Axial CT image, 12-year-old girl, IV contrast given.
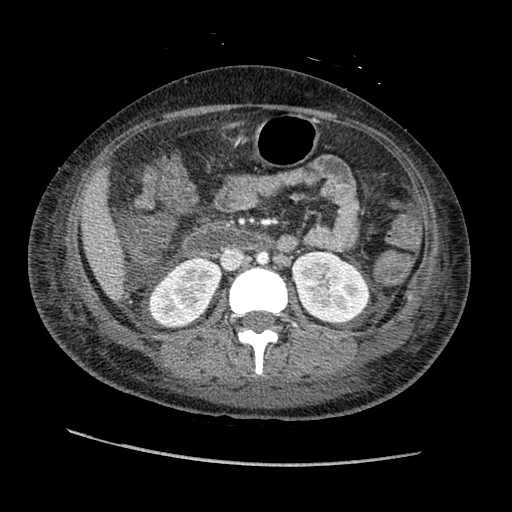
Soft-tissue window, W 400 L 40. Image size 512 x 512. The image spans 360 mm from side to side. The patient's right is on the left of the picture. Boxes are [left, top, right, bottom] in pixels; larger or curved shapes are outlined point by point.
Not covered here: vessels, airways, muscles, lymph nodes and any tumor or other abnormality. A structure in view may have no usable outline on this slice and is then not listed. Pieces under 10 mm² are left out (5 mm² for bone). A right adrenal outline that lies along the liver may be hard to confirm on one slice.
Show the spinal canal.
At [243, 310, 271, 331].
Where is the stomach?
Outline 280,114 304,116 317,127 318,136 314,148 304,159 296,164 268,164 261,158 256,149 258,132 264,121 271,116; about 13.1 cm² on this slice.
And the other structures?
Liver: outline 102,164 107,167 106,204 117,235 123,266 122,291 117,299 107,293 94,273 83,247 80,231 82,199 90,178; about 17.7 cm² on this slice
Duodenum: [182, 227, 275, 259]; about 10.0 cm² on this slice
Small intestine: [133, 164, 158, 209]; outline 323,155 341,159 351,169 355,179 358,233 354,246 348,250 331,251 304,243 304,235 312,226 324,225 329,228 336,211 335,206 315,186 289,187 257,205 233,212 223,212 215,206 216,195 230,174 277,174 303,166; [278, 233, 298, 252]; about 35.5 cm² on this slice
Large intestine: outline 171,150 179,155 187,170 195,190 196,204 190,212 179,216 170,241 155,259 147,262 138,261 130,253 124,238 123,215 128,206 140,213 148,213 156,207 161,182 161,168 156,158; outline 398,202 412,202 417,206 421,218 421,240 417,257 407,276 398,283 384,284 374,276 373,265 378,255 386,249 383,239 384,234 398,211 393,204; about 34.2 cm² on this slice
Right kidney: outline 193,258 205,258 219,266 220,276 217,284 207,306 200,315 181,325 164,325 155,320 150,312 149,301 152,293 176,266; about 16.9 cm² on this slice
Left kidney: outline 320,251 334,254 355,267 368,288 368,296 363,307 349,321 343,323 324,321 311,314 299,297 292,276 292,266 302,255; about 20.4 cm² on this slice
Skeleton: [229, 268, 287, 315]; outline 250,329 257,334 268,329 275,332 277,336 277,339 274,342 269,341 264,347 262,371 259,374 255,370 255,352 253,346 248,343 241,342 238,337 238,334 240,332
Outer skin contour: outline 242,64 275,66 310,74 352,92 381,110 403,127 437,163 463,214 471,273 465,305 451,337 426,371 407,388 381,403 349,415 314,421 210,417 170,409 124,393 90,375 62,350 44,325 32,297 28,277 28,240 32,221 46,187 70,154 101,124 145,94 189,74